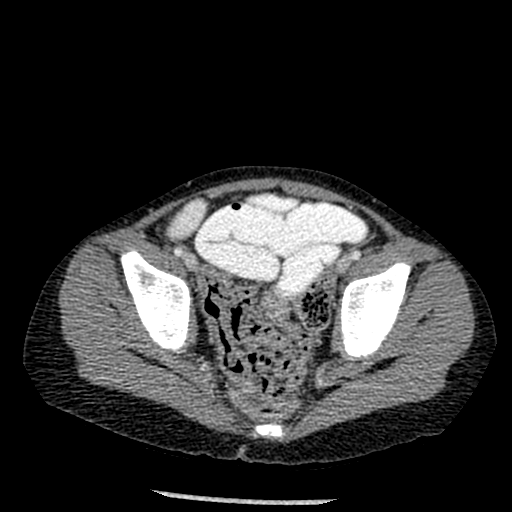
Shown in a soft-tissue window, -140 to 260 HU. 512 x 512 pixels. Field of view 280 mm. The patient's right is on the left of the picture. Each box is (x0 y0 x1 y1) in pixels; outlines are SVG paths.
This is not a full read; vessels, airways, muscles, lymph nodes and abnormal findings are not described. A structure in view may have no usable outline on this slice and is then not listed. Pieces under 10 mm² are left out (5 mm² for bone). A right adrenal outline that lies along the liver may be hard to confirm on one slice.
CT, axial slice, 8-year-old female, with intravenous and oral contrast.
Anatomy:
Small intestine: outline M266 191L330 202L346 208L365 221L367 234L357 243H344L335 258L296 293L276 291L220 271L201 258L192 245L173 243L165 234L168 219L192 197L204 196L229 202Z
Large intestine: outline M203 272L228 276L290 298L298 295L321 273H331L335 278L333 314L311 358L305 361L279 349L257 346L221 361L198 304L196 278Z
Rectum: outline M256 346L287 353L296 361L302 373V396L296 407L279 419L260 420L248 415L233 403L226 389L225 367L228 361L239 351Z
Skeleton: outline M131 251L137 252L156 269L179 278L188 289L190 298L188 329L184 342L175 349L162 347L156 342L138 314L121 259L124 254Z; (256 424 282 436); outline M396 263L409 266L396 318L377 349L364 356H352L345 350L341 330L344 291L351 282L384 272Z
Outer skin contour: outline M250 165L307 168L351 182L428 232L474 278L493 319V349L471 393L440 431L354 459L286 467L220 460L153 447L61 411L43 397L26 367L24 339L38 296L62 258L94 230L188 180L223 168Z